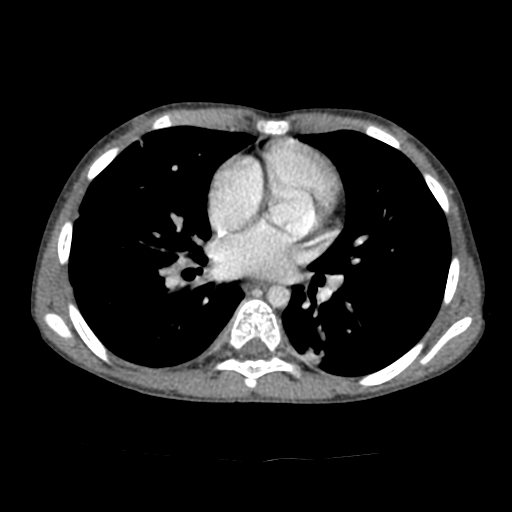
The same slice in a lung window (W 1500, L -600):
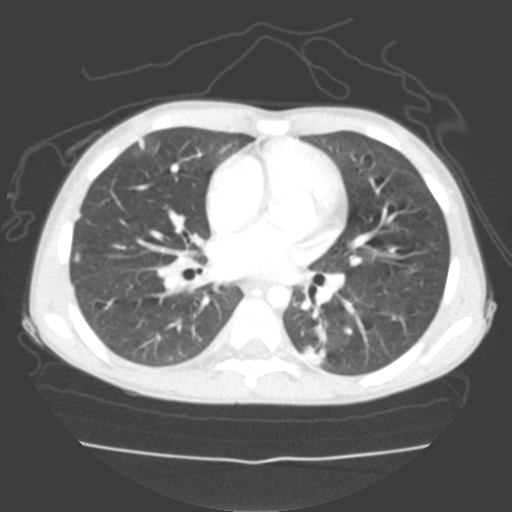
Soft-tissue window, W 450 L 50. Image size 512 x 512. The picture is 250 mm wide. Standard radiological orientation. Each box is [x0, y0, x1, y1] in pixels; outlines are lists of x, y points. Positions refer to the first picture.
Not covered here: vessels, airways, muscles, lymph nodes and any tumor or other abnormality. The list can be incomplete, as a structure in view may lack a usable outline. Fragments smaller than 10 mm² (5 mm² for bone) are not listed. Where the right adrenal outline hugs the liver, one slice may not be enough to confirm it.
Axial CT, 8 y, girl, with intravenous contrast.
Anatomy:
[{"structure": "right lung", "location": ["outline 178,126 242,132 254,139 223,160 211,175 205,196 210,234 206,239 196,233 189,236 206,258 203,264 193,257 195,252 192,250 169,249 141,239 137,241 151,250 176,256 168,265 157,268 165,287 159,296 161,298 184,290 192,292 206,284 211,284 214,290 221,285 233,284 239,287 243,296 201,352 172,365 144,365 109,349 82,314 70,281 72,236 74,223 80,216 80,206 94,179 132,144 137,143 143,148 147,134 with a hole 170,210 184,217 184,228 179,233 169,218", "[183, 268, 198, 279]"]},
{"structure": "heart", "location": ["outline 271,138 296,140 322,153 337,170 345,193 344,222 336,237 305,267 277,279 238,275 225,269 214,249 208,210 210,184 218,166 256,142"]},
{"structure": "spinal canal", "location": ["[244, 338, 265, 354]"]},
{"structure": "esophagus", "location": ["[246, 280, 265, 290]"]},
{"structure": "left lung", "location": ["outline 339,130 364,134 400,152 417,169 439,205 449,234 449,266 443,296 429,326 396,359 361,375 339,375 323,369 321,364 326,351 323,348 316,351 310,345 299,351 292,344 282,321 295,286 299,286 305,295 300,307 303,310 311,308 311,316 316,318 320,305 344,284 342,273 325,273 325,280 317,286 314,299 308,295 316,273 309,266 344,229 347,202 342,177 334,162 322,150 301,138 with a hole 362,233 368,233 370,237 361,246 353,248 351,242 with a hole 351,255 362,260 353,266 349,262 with a hole 319,323 326,332 325,342 315,331"]},
{"structure": "skeleton", "location": ["[46, 314, 70, 337]", "outline 67,223 71,226 71,240 69,252 66,259 60,261 57,251 58,238 62,228", "outline 70,307 73,307 77,310 89,329 103,347 104,356 102,358 96,355 90,349 78,333 70,317", "[88, 149, 116, 178]", "[154, 115, 170, 127]", "outline 274,358 277,358 292,365 295,368 297,374 285,370 269,371 255,378 255,385 251,387 246,384 245,380 247,377 242,373 234,369 228,370 220,369 218,367 219,364 227,360 234,360 243,363 248,360 256,361 260,359 265,362 269,362", "outline 252,300 261,300 264,302 275,317 279,331 279,341 272,349 270,349 257,334 251,337 240,347 234,346 230,341 232,338 232,328 239,312 246,303", "[258, 120, 287, 133]", "outline 418,345 421,347 415,358 398,374 380,384 364,385 362,383 362,381 365,378 389,366", "[366, 126, 398, 147]", "outline 466,317 471,319 469,325 463,331 446,341 428,361 422,363 421,360 432,349 440,338 456,322", "[425, 175, 448, 210]", "[445, 260, 459, 302]"]},
{"structure": "outer skin contour", "location": ["outline 180,102 230,103 269,111 307,108 358,110 385,118 417,139 453,180 479,255 484,282 484,326 473,349 456,365 431,379 384,395 339,403 204,402 158,397 110,382 69,362 53,350 34,323 31,290 40,241 58,196 78,163 101,138 140,114"]}]